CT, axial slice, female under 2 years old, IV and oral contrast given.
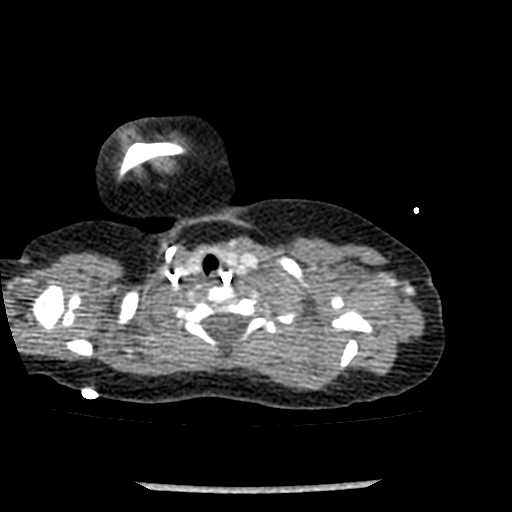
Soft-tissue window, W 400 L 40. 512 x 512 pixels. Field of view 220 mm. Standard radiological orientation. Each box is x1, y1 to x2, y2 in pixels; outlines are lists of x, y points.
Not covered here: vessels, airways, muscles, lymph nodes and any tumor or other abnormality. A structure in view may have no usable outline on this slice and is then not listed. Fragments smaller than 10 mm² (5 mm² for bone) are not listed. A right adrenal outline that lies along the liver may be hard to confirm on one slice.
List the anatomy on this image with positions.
- Vertebral canal: x1=203 y1=312 x2=248 y2=342
- Esophagus: x1=215 y1=263 x2=238 y2=285
- Bone: x1=33 y1=286 x2=63 y2=329; x1=63 y1=294 x2=80 y2=325; x1=67 y1=340 x2=91 y2=355; x1=120 y1=293 x2=137 y2=322; outline [199, 303, 205, 304, 212, 310, 211, 313, 203, 317, 197, 323, 207, 336, 214, 342, 213, 344, 191, 333, 186, 328, 186, 323, 188, 321, 184, 317, 179, 317, 177, 315, 182, 312, 192, 311]; x1=208 y1=287 x2=233 y2=301; x1=224 y1=299 x2=255 y2=315; x1=248 y1=318 x2=275 y2=332; x1=279 y1=314 x2=293 y2=323; x1=280 y1=258 x2=301 y2=278; x1=332 y1=297 x2=343 y2=308; x1=332 y1=311 x2=371 y2=332; x1=341 y1=340 x2=357 y2=366
- Body surface (skin): outline [164, 115, 194, 116, 213, 127, 227, 152, 235, 185, 245, 198, 299, 198, 335, 204, 372, 222, 413, 251, 427, 268, 435, 285, 445, 328, 441, 355, 428, 376, 406, 391, 374, 401, 336, 409, 289, 410, 219, 398, 168, 403, 99, 399, 78, 393, 32, 370, 18, 349, 1, 305, 1, 260, 13, 256, 48, 232, 93, 216, 100, 206, 95, 180, 96, 161, 105, 141, 126, 123]